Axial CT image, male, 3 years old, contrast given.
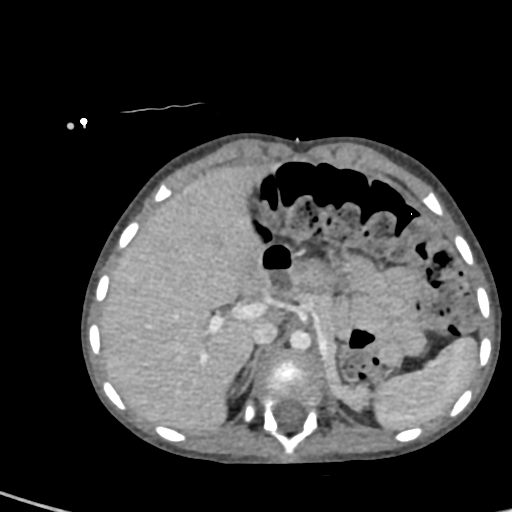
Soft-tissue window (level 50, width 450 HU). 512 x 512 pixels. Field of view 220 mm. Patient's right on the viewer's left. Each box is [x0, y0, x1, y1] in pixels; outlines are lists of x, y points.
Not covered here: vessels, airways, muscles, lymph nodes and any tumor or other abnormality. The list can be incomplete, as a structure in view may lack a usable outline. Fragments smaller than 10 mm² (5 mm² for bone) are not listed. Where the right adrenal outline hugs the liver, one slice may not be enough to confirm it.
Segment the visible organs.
Vertebral canal: [276, 401, 304, 426]
Liver: outline 248,165 271,167 253,179 244,199 245,216 256,245 257,294 252,298 237,296 227,305 210,309 206,327 211,337 228,320 245,324 251,332 251,352 225,393 226,412 219,425 184,429 152,423 132,411 104,370 100,310 109,292 114,269 148,216 160,205 210,174
Spleen: outline 464,338 472,338 476,342 476,369 467,387 449,409 433,420 404,429 390,429 380,424 373,406 375,391 394,376 423,369 444,348
Stomach: [295, 257, 345, 292]
Pancreas: outline 299,293 315,295 327,293 331,297 332,301 327,309 327,313 334,338 335,367 343,385 356,386 361,384 369,388 369,400 362,410 353,409 336,397 332,392 327,380 327,342 324,336 322,322 319,315 311,307 293,298
Duodenum: [259, 243, 296, 297]
Small bowel: outline 355,255 371,258 378,269 405,267 429,296 432,326 424,331 427,344 418,356 407,355 398,370 385,366 372,350 349,347 334,333 329,310 336,296 343,293 348,285 346,267 350,257
Large bowel: outline 290,159 322,160 369,170 399,184 429,216 463,262 477,309 476,328 457,337 437,331 432,298 418,277 403,263 347,251 319,241 294,242 277,237 265,245 260,244 248,220 250,190 253,183 269,173 276,162; [339, 349, 383, 385]
Right adrenal: outline 259,347 262,348 257,359 252,378 245,390 236,397 238,391 243,386 250,375 250,366 242,380 240,382 239,380 249,361 254,358 254,352
Right kidney: [229, 385, 237, 396]
Bone: [89, 325, 99, 353]; [96, 276, 108, 300]; [104, 382, 124, 409]; [120, 223, 138, 247]; [155, 185, 170, 201]; [156, 426, 184, 441]; [246, 408, 253, 419]; outline 268,400 272,402 270,406 270,411 276,423 275,432 288,440 290,440 303,431 304,423 311,412 315,414 316,426 296,444 291,452 287,452 286,448 278,438 264,427 264,415 266,411 266,402; [274, 362, 299, 381]; [396, 428, 420, 441]; [423, 193, 441, 214]; [451, 391, 471, 415]; [455, 236, 472, 264]; [477, 288, 489, 317]; [480, 339, 490, 365]
Body surface (skin): outline 236,133 262,133 292,139 347,136 374,140 414,158 449,192 489,265 501,308 501,335 495,368 483,396 470,414 448,433 417,450 384,459 342,463 218,463 180,456 151,445 126,428 103,404 88,374 81,341 84,298 98,256 125,209 162,166 192,147